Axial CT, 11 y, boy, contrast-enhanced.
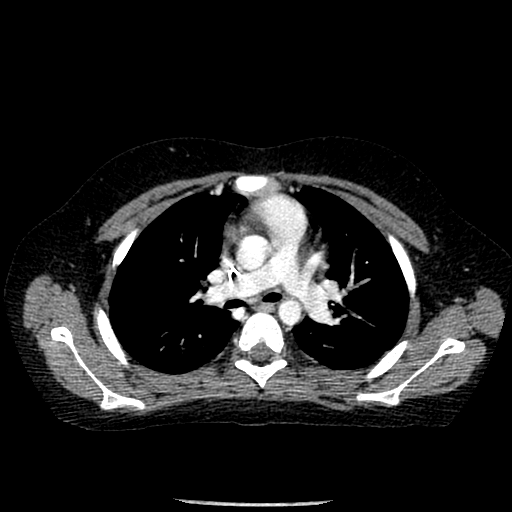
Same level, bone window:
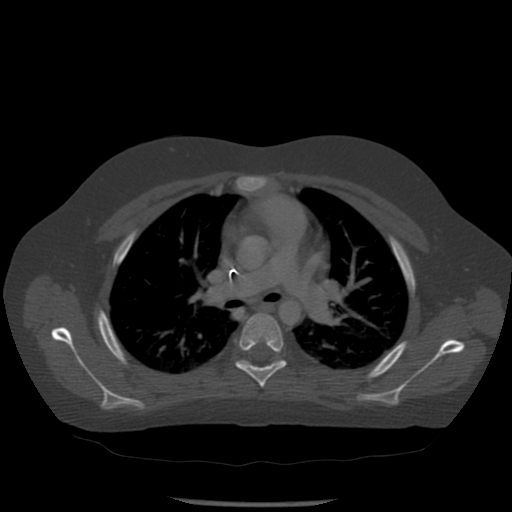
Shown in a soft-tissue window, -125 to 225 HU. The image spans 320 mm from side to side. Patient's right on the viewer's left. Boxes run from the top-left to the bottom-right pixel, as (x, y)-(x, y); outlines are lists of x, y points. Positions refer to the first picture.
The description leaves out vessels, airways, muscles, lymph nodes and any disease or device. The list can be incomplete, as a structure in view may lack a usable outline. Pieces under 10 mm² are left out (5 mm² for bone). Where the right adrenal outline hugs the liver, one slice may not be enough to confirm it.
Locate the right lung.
Outline (195, 194) (235, 194) (238, 199) (221, 224) (217, 264) (204, 275) (202, 270) (193, 267) (199, 285) (187, 302) (193, 305) (194, 314) (198, 303) (226, 310) (237, 325) (212, 357) (186, 371) (171, 373) (149, 367) (123, 345) (110, 318) (110, 293) (120, 265) (140, 235) (169, 208) with a hole (198, 232) (198, 257) (193, 260) (193, 240) with a hole (180, 257) (192, 262) (180, 266) (177, 261) with a hole (165, 329) (174, 332) (162, 338) (154, 335) with a hole (182, 336) (186, 338) (184, 344) (190, 352) (183, 356) (177, 347).
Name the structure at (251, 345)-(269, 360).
Vertebral canal.
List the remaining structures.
- Esophagus: (254, 304)-(276, 312)
- Left lung: outline (304, 188) (331, 194) (359, 213) (385, 241) (405, 283) (407, 313) (401, 333) (389, 348) (360, 367) (334, 368) (323, 363) (301, 347) (293, 331) (305, 320) (333, 328) (346, 326) (346, 318) (359, 320) (376, 330) (379, 328) (345, 301) (351, 292) (359, 290) (372, 279) (356, 276) (356, 254) (360, 246) (351, 247) (345, 283) (331, 277) (330, 239) (316, 216) (298, 198) with a hole (323, 341) (334, 345) (336, 349) (322, 348)
- Bone: outline (62, 326) (70, 332) (72, 336) (73, 346) (77, 354) (93, 376) (111, 392) (120, 396) (138, 400) (143, 404) (143, 407) (140, 408) (131, 404) (121, 404) (109, 408) (103, 407) (101, 404) (104, 398) (103, 390) (79, 363) (72, 349) (65, 342) (55, 340) (52, 338) (51, 331) (54, 328); outline (100, 311) (105, 314) (108, 320) (115, 339) (123, 353) (125, 363) (121, 362) (109, 350) (102, 338) (98, 327) (98, 315); outline (132, 232) (135, 232) (135, 235) (127, 252) (120, 262) (114, 263) (114, 254) (123, 241); outline (240, 360) (245, 360) (253, 366) (258, 367) (263, 367) (280, 360) (285, 361) (285, 365) (276, 370) (265, 381) (263, 386) (261, 386) (248, 373) (236, 366) (235, 363); (236, 176)-(265, 191); (239, 314)-(283, 351); outline (449, 338) (462, 342) (464, 345) (463, 349) (456, 353) (445, 353) (439, 356) (422, 371) (416, 374) (407, 382) (399, 392) (397, 396) (398, 400) (396, 403) (388, 403) (378, 399) (358, 398) (360, 394) (386, 392) (398, 387) (421, 369) (437, 353) (440, 346); outline (402, 342) (405, 342) (406, 347) (404, 348) (397, 360) (384, 372) (373, 377) (369, 377) (371, 371) (381, 360); outline (391, 238) (394, 239) (400, 245) (409, 261) (415, 281) (415, 287) (413, 290) (409, 287) (400, 264) (392, 249) (392, 245) (390, 242)
- Body surface (skin): outline (175, 136) (211, 138) (247, 146) (274, 146) (317, 136) (348, 136) (380, 144) (415, 164) (459, 215) (510, 252) (510, 297) (497, 339) (477, 383) (449, 421) (433, 427) (182, 423) (129, 431) (94, 431) (72, 425) (53, 411) (22, 359) (2, 298) (2, 287) (14, 252) (36, 224) (60, 207) (105, 162) (134, 146)